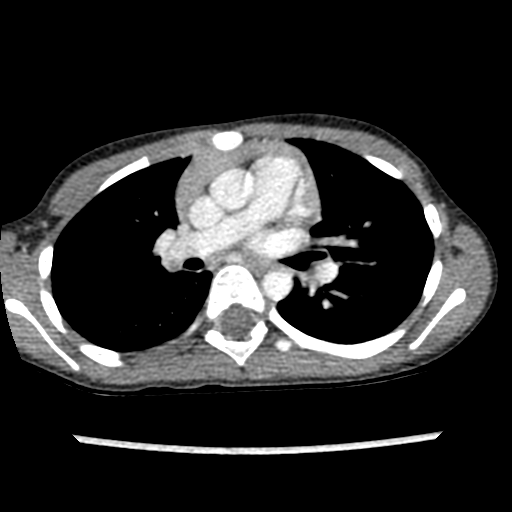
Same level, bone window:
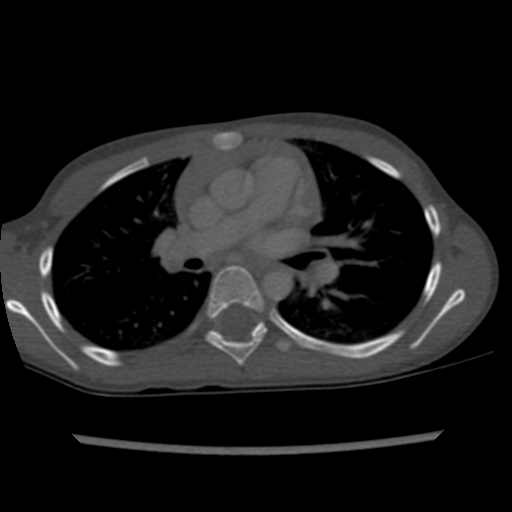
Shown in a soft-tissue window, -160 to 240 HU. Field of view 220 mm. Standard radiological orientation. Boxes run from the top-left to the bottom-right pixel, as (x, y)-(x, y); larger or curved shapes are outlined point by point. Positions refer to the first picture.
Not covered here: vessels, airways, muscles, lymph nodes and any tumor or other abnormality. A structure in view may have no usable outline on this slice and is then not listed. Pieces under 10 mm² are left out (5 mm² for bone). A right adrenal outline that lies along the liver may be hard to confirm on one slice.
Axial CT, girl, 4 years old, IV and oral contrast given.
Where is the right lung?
Outline (171, 160) (181, 160) (184, 166) (173, 189) (171, 216) (157, 233) (150, 254) (167, 274) (208, 273) (207, 292) (190, 322) (174, 335) (140, 348) (106, 347) (75, 329) (56, 302) (52, 273) (56, 244) (69, 223) (108, 188) (136, 172).
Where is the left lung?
Outline (312, 142) (341, 148) (403, 184) (418, 202) (431, 235) (431, 260) (416, 303) (395, 326) (375, 337) (355, 342) (325, 339) (294, 326) (279, 310) (282, 301) (299, 294) (317, 300) (324, 310) (328, 310) (332, 306) (330, 296) (335, 292) (332, 284) (342, 265) (332, 251) (356, 244) (352, 238) (343, 235) (318, 236) (312, 231) (324, 217) (320, 189) (307, 155).
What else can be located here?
Spinal canal: (219, 303)-(253, 337)
Heart: outline (261, 154) (288, 158) (311, 179) (319, 209) (309, 236) (299, 246) (271, 256) (223, 254) (204, 247) (186, 221) (194, 201) (204, 185) (220, 170) (243, 158)
Thymus: outline (261, 138) (280, 140) (297, 149) (306, 159) (311, 169) (310, 171) (306, 170) (293, 158) (278, 152) (262, 151) (245, 155) (231, 161) (213, 173) (204, 182) (186, 213) (182, 216) (178, 213) (176, 204) (177, 187) (186, 168) (195, 157) (207, 151) (230, 149) (242, 142)
Esophagus: (242, 256)-(271, 275)
Bones: outline (11, 298) (20, 301) (27, 308) (53, 343) (75, 362) (78, 366) (77, 369) (74, 369) (46, 341) (37, 328) (28, 319) (18, 313) (10, 311) (6, 307) (6, 300); (38, 246)-(52, 278); (40, 290)-(65, 332); outline (83, 345) (92, 345) (115, 352) (118, 355) (118, 360) (121, 363) (116, 366) (107, 366) (101, 364) (86, 355) (81, 350) (80, 348); outline (142, 158) (145, 158) (147, 163) (146, 165) (130, 172) (99, 190) (103, 183) (110, 176) (128, 164); outline (259, 321) (263, 322) (267, 330) (263, 335) (261, 341) (244, 360) (242, 364) (239, 364) (229, 354) (212, 345) (206, 340) (206, 334) (210, 330) (215, 330) (219, 332) (225, 340) (235, 342) (247, 342) (252, 338) (250, 333); (207, 265)-(263, 318); (212, 132)-(241, 150); outline (272, 308) (274, 308) (283, 320) (300, 332) (312, 338) (331, 344) (354, 345) (381, 338) (399, 330) (403, 330) (404, 332) (391, 345) (376, 354) (365, 358) (344, 357) (326, 351) (302, 347) (270, 319) (269, 313); (366, 156)-(401, 177); outline (458, 288) (463, 289) (465, 292) (465, 297) (463, 301) (455, 305) (445, 313) (415, 348) (410, 348) (410, 345) (420, 336) (438, 313) (446, 300); (424, 204)-(441, 236); (424, 261)-(442, 303)
Skin surface: outline (286, 113) (342, 116) (367, 122) (388, 132) (424, 163) (449, 196) (481, 229) (495, 257) (496, 287) (486, 313) (459, 344) (420, 367) (353, 383) (275, 389) (151, 389) (128, 394) (101, 393) (82, 387) (40, 369) (24, 357) (1, 306) (4, 300) (0, 280) (1, 226) (32, 208) (71, 162) (104, 144) (157, 130)